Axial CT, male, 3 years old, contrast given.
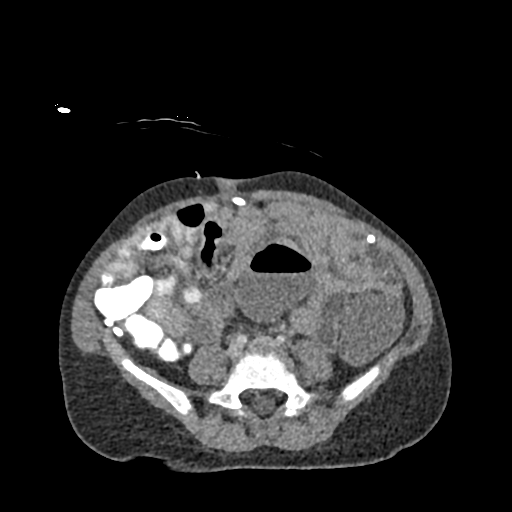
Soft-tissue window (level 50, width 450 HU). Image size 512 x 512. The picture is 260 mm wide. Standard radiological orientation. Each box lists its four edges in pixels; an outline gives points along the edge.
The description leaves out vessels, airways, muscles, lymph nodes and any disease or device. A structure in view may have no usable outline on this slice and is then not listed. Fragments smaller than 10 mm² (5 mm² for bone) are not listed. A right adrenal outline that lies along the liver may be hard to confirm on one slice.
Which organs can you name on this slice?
Small intestine and large intestine.
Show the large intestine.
Outline (137, 311) (157, 324) (170, 337) (192, 344) (194, 346) (192, 351) (185, 358) (175, 363) (159, 361) (150, 352) (142, 352) (123, 334) (125, 320); outline (369, 290) (384, 291) (401, 299) (405, 305) (406, 322) (398, 337) (382, 354) (371, 362) (355, 368) (344, 363) (339, 356) (341, 320) (346, 304) (357, 295).
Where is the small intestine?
Outline (238, 196) (292, 200) (335, 213) (361, 226) (382, 244) (392, 258) (403, 279) (404, 296) (402, 298) (383, 289) (369, 289) (349, 299) (341, 312) (336, 354) (318, 340) (297, 331) (284, 316) (261, 322) (243, 312) (228, 325) (220, 341) (214, 345) (173, 337) (136, 309) (123, 320) (121, 334) (115, 334) (94, 305) (102, 272) (115, 251) (141, 227) (168, 210) (194, 201).
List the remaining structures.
Bones: outline (124, 359) (128, 359) (135, 366) (157, 380) (181, 391) (185, 395) (190, 405) (187, 412) (181, 413) (154, 387) (139, 379) (126, 369) (122, 364) (122, 361); outline (254, 354) (263, 357) (271, 355) (276, 358) (284, 369) (294, 377) (297, 384) (309, 395) (305, 404) (298, 408) (294, 414) (287, 415) (285, 413) (288, 395) (275, 387) (248, 387) (242, 390) (238, 394) (241, 413) (237, 409) (210, 401) (212, 394) (219, 392) (226, 385) (240, 361) (247, 355); outline (375, 367) (378, 369) (376, 376) (356, 396) (351, 399) (346, 399) (343, 395) (344, 390)
Skin surface: outline (281, 171) (306, 173) (341, 190) (395, 231) (422, 261) (439, 298) (451, 353) (449, 394) (437, 422) (421, 439) (400, 452) (381, 461) (352, 467) (197, 472) (150, 459) (112, 459) (89, 447) (68, 418) (58, 355) (62, 303) (84, 255) (130, 201) (157, 184) (191, 176) (240, 178)